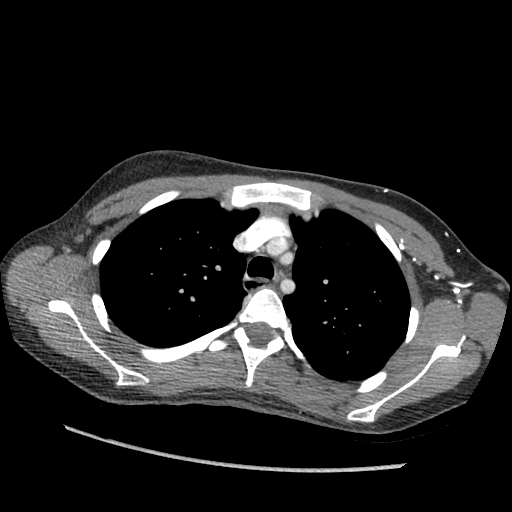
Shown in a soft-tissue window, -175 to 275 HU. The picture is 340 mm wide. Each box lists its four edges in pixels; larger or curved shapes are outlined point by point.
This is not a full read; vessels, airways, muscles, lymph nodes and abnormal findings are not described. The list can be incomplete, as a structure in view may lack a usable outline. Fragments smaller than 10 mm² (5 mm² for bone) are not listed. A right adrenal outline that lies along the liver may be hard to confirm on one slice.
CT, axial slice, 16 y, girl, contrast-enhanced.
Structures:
- Right lung: outline (208, 198) (227, 211) (257, 211) (255, 219) (232, 241) (233, 247) (246, 257) (242, 277) (245, 295) (241, 306) (225, 325) (190, 341) (169, 347) (141, 343) (121, 330) (109, 316) (101, 294) (100, 264) (114, 238) (139, 217) (176, 200); about 76.3 cm² on this slice
- Esophagus: left=243, top=279, right=275, bottom=290; about 1.1 cm² on this slice
- Spinal canal: left=247, top=321, right=272, bottom=345
- Thymus: left=260, top=206, right=288, bottom=218
- Left lung: outline (325, 210) (336, 210) (350, 216) (377, 237) (395, 261) (409, 297) (403, 340) (374, 373) (362, 379) (335, 379) (317, 371) (294, 340) (294, 326) (284, 308) (284, 298) (296, 290) (292, 269) (298, 244) (291, 218) (309, 224); about 69.1 cm² on this slice
- Skeleton: outline (52, 300) (62, 300) (69, 304) (85, 334) (111, 360) (126, 369) (144, 376) (148, 380) (145, 380) (143, 384) (139, 387) (120, 387) (116, 379) (119, 374) (115, 367) (108, 359) (96, 351) (90, 345) (84, 338) (78, 325) (71, 316) (63, 312) (53, 312) (49, 309) (48, 303); outline (103, 240) (108, 240) (109, 246) (102, 257) (96, 263) (94, 263) (92, 261) (94, 250) (97, 245); outline (95, 294) (99, 296) (102, 300) (109, 330) (107, 330) (100, 323) (94, 310) (92, 297); outline (170, 191) (177, 192) (177, 195) (164, 203) (152, 207) (146, 211) (140, 212) (143, 206) (150, 200) (163, 193); outline (233, 323) (235, 323) (234, 326) (214, 338) (215, 340) (223, 340) (227, 343) (227, 345) (218, 350) (212, 351) (208, 345) (202, 350) (192, 352) (176, 360) (167, 362) (155, 362) (149, 360) (142, 352) (142, 350) (145, 349) (168, 349) (181, 346); left=231, top=182, right=310, bottom=210; outline (239, 327) (243, 328) (249, 340) (247, 343) (249, 347) (265, 349) (268, 343) (278, 336) (283, 341) (283, 346) (281, 348) (266, 356) (255, 367) (252, 381) (249, 386) (246, 384) (248, 369) (244, 359) (243, 352) (238, 341) (234, 336) (234, 331); outline (262, 289) (269, 289) (273, 291) (278, 297) (290, 330) (291, 338) (302, 357) (299, 357) (290, 347) (284, 337) (284, 330) (281, 327) (272, 327) (265, 321) (240, 321) (239, 317) (248, 304) (250, 299) (249, 297) (253, 296); outline (463, 338) (464, 339) (459, 347) (460, 351) (455, 357) (441, 356) (434, 360) (425, 372) (415, 382) (387, 399) (375, 411) (372, 421) (355, 421) (348, 418) (348, 414) (352, 409) (372, 405) (392, 394) (411, 381) (425, 367) (438, 345) (454, 345) (456, 347); outline (380, 372) (384, 372) (386, 375) (383, 381) (378, 386) (368, 392) (358, 391) (358, 389) (364, 381); outline (377, 224) (381, 226) (389, 234) (392, 241) (399, 250) (401, 255) (401, 258) (399, 260) (396, 258) (378, 235) (376, 231); left=406, top=308, right=418, bottom=342
- Outer skin contour: outline (156, 150) (192, 152) (250, 166) (308, 172) (372, 184) (404, 194) (429, 209) (510, 287) (493, 350) (467, 398) (458, 406) (404, 431) (359, 435) (227, 405) (130, 406) (106, 403) (39, 363) (19, 345) (12, 332) (1, 296) (1, 258) (25, 235) (66, 212) (110, 168) (134, 155)